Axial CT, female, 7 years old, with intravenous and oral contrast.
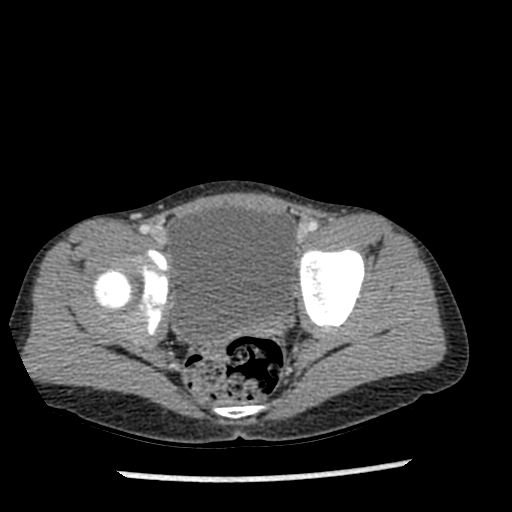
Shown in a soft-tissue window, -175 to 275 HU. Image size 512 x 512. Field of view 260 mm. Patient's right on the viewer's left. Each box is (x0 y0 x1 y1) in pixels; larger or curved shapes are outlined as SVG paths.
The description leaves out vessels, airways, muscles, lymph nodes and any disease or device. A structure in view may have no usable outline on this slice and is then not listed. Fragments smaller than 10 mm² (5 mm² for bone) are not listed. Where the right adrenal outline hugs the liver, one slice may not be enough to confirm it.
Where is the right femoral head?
At (94 271 130 308).
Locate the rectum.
Outline M241 332L272 336L283 344L286 357L279 385L268 399L260 403L220 406L200 403L187 391L182 381L181 367L185 356L192 350L210 349L223 339Z.
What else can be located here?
Urinary bladder: outline M229 206L262 209L287 215L293 220V307L288 315L269 316L247 323L213 344L199 347L183 335L176 320L169 226L179 216Z
Other bones: (143 266 167 334); (148 250 167 269); (215 405 263 417); outline M345 249L357 252L363 262L364 274L358 296L352 310L338 326L318 325L307 313L303 300L300 281L301 259L309 251L336 252Z
Skin surface: outline M226 180L260 182L316 200L371 210L416 237L438 264L464 323L468 358L461 377L446 389L369 421L332 433L289 441L199 444L159 441L92 423L48 402L28 372L12 330V312L18 292L30 264L42 247L60 232L87 218L143 206L198 184Z